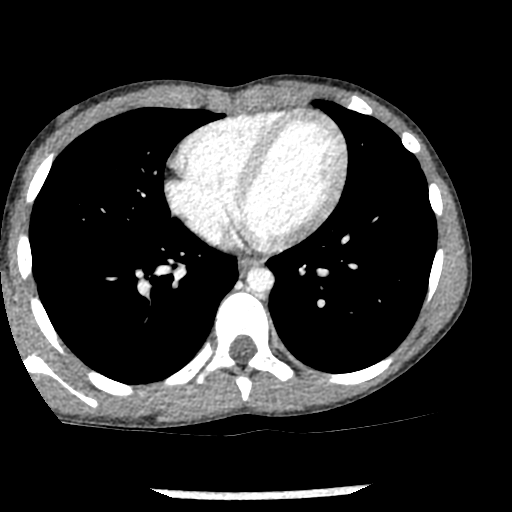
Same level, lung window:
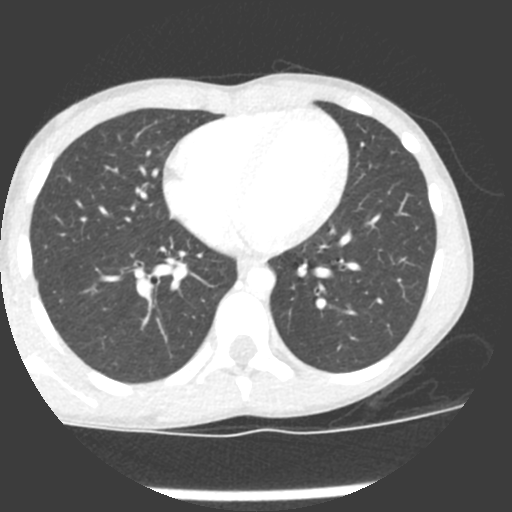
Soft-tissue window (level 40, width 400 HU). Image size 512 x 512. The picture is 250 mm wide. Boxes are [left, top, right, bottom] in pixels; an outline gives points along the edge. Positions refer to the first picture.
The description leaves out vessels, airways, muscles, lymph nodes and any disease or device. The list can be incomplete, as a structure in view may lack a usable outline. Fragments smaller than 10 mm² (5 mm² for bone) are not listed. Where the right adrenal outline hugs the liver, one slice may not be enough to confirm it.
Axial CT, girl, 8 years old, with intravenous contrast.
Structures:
| Label | Position |
|---|---|
| Right lung | outline 139,108 206,110 219,116 192,129 173,146 163,165 161,184 169,216 205,245 234,258 237,278 217,304 213,322 202,343 184,365 161,379 125,383 87,365 52,324 40,298 32,268 30,220 34,203 52,165 62,152 97,124 with a hole 167,257 185,263 188,273 176,290 170,287 171,275 152,277 152,306 148,309 147,300 135,289 133,270 142,267 150,272 157,264 165,263 |
| Heart | outline 287,108 320,112 341,133 346,148 346,170 335,205 306,236 276,252 243,254 211,245 175,215 168,203 165,172 170,156 185,137 203,126 244,114 |
| Spinal canal | [229, 336, 257, 363] |
| Esophagus | [237, 256, 262, 278] |
| Left lung | outline 318,100 370,116 399,139 415,157 425,177 427,199 435,219 435,252 425,294 413,324 397,346 384,357 366,367 341,373 323,371 301,361 278,334 270,311 270,294 276,276 268,261 312,235 336,208 346,185 348,144 340,126 314,103 with a hole 348,232 350,240 342,246 339,240 with a hole 320,266 330,271 328,277 319,278 314,273 with a hole 319,297 326,300 321,309 315,304 |
| Skeleton | [17, 236, 31, 278]; outline 33,354 41,358 63,382 86,397 94,399 97,402 97,405 95,407 92,407 87,404 50,375 30,371 25,365 25,360 28,356; outline 51,154 52,159 43,183 34,198 31,201 28,201 27,191 29,184 41,163; outline 32,299 37,299 44,309 56,334 56,339 62,349 62,352 59,351 48,341 37,324 31,308; outline 91,372 100,374 106,378 124,384 131,389 131,392 127,395 121,396 106,392 98,388 90,380 88,375; outline 207,344 209,344 211,353 203,365 189,380 181,384 170,385 166,383 166,380 168,378 185,367; outline 240,292 250,294 261,304 267,318 269,350 275,358 291,370 291,377 283,381 269,371 251,366 249,361 258,349 247,334 238,334 229,345 228,354 234,362 232,365 206,370 216,354 218,346 216,322 219,309 228,297; [236, 377, 251, 400]; outline 388,359 390,359 391,361 383,371 376,376 363,382 357,384 342,384 330,381 333,375 348,374 363,370; [348, 96, 371, 113]; [402, 132, 420, 152]; outline 440,249 443,252 442,270 436,288 431,297 428,299 430,289 429,279 432,264 437,251; [429, 183, 442, 214] |
| Outer skin contour | outline 281,74 320,76 359,86 394,106 423,134 455,190 469,240 471,280 459,315 433,347 397,377 359,399 325,411 285,417 239,415 196,425 146,431 85,426 62,419 47,403 26,368 1,302 1,210 28,146 67,109 119,86 150,80 184,80 231,86 |